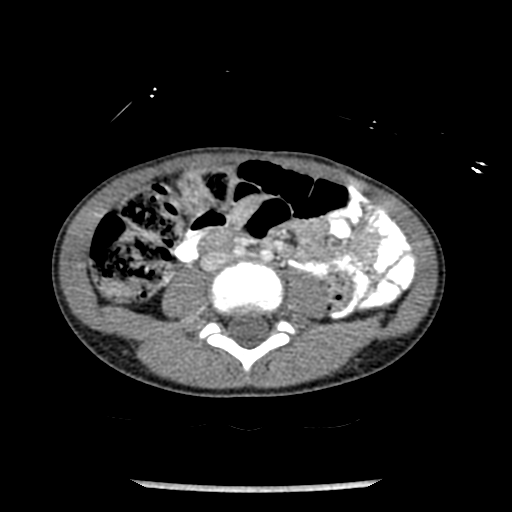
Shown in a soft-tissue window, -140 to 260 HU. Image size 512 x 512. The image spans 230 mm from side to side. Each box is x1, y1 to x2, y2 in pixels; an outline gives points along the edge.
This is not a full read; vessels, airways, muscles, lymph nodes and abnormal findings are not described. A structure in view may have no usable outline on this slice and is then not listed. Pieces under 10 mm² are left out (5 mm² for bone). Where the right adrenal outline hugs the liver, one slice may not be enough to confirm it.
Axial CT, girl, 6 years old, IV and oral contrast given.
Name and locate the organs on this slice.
| Organ or tissue | Where |
|---|---|
| Large intestine | outline [202, 169, 226, 170, 231, 177, 230, 194, 223, 203, 199, 215, 181, 235, 171, 254, 169, 278, 159, 290, 140, 300, 105, 299, 89, 270, 89, 242, 96, 224, 122, 200, 145, 185]; x1=323 y1=272 x2=351 y2=311 |
| Small intestine | outline [256, 160, 322, 174, 352, 185, 386, 213, 415, 252, 416, 274, 404, 296, 381, 311, 352, 319, 332, 320, 327, 317, 328, 311, 342, 311, 354, 299, 353, 282, 344, 272, 330, 273, 323, 279, 303, 278, 253, 244, 234, 245, 200, 257, 190, 265, 179, 265, 174, 257, 176, 246, 197, 218, 231, 193, 232, 167, 237, 162] |
| Bones | outline [280, 322, 288, 323, 294, 330, 292, 333, 288, 331, 283, 332, 288, 336, 288, 341, 283, 345, 270, 349, 254, 361, 247, 369, 235, 356, 228, 351, 208, 343, 206, 336, 200, 337, 200, 332, 208, 324, 212, 323, 219, 328, 220, 334, 234, 341, 240, 347, 245, 349, 253, 349, 265, 342, 274, 334, 280, 333, 281, 332, 277, 328, 277, 325]; outline [240, 262, 264, 265, 275, 273, 281, 284, 280, 301, 275, 307, 264, 309, 251, 301, 224, 310, 216, 306, 215, 295, 212, 290, 214, 280, 225, 268] |
| Skin surface | outline [212, 146, 232, 147, 260, 155, 306, 153, 320, 156, 378, 180, 411, 203, 435, 233, 445, 266, 438, 309, 418, 341, 397, 360, 367, 376, 315, 391, 270, 397, 204, 397, 177, 393, 125, 375, 92, 353, 66, 321, 52, 282, 54, 245, 66, 218, 90, 191, 126, 168, 173, 152] |